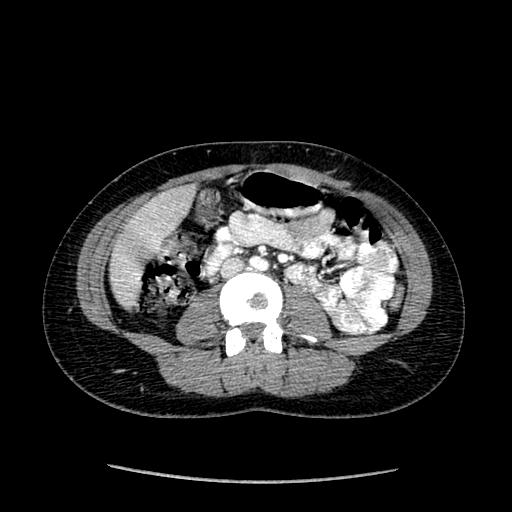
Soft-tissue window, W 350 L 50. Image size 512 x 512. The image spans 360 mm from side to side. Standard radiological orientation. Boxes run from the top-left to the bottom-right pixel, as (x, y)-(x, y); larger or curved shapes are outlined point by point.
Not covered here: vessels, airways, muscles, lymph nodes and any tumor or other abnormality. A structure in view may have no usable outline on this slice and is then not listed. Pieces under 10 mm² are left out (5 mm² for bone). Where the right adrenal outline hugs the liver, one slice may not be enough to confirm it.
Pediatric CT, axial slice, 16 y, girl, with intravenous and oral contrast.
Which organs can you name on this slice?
Liver, stomach, duodenum, small intestine and large intestine.
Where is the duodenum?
Outline (222, 244) (231, 245) (233, 251) (230, 255) (223, 259) (218, 271) (214, 275) (209, 276) (205, 270) (206, 260) (210, 252) (215, 247); 2.6 cm².
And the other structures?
Liver: outline (191, 183) (197, 186) (188, 211) (145, 262) (135, 305) (132, 309) (125, 309) (114, 295) (109, 273) (111, 255) (120, 235) (133, 215) (151, 198) (168, 189); 23.5 cm²
Stomach: outline (258, 169) (271, 170) (312, 184) (323, 194) (323, 204) (317, 211) (300, 216) (269, 215) (251, 208) (242, 197) (240, 185) (245, 175); 14.9 cm²
Small intestine: outline (325, 208) (334, 210) (331, 233) (340, 241) (366, 248) (377, 247) (384, 241) (397, 256) (393, 290) (383, 302) (387, 321) (371, 333) (349, 335) (339, 331) (315, 296) (294, 285) (283, 273) (287, 267) (302, 262) (315, 268) (322, 283) (337, 286) (342, 274) (353, 263) (337, 261) (336, 250) (327, 246) (319, 259) (309, 260) (267, 244) (238, 247) (227, 241) (213, 242) (216, 232) (235, 211) (287, 222) (314, 216); 49.4 cm²
Large intestine: outline (207, 185) (227, 192) (228, 212) (226, 220) (211, 235) (203, 257) (203, 274) (193, 298) (167, 317) (142, 312) (139, 300) (145, 268) (169, 237) (191, 218) (198, 193); (331, 194)-(383, 246); outline (399, 274) (401, 274) (404, 282) (404, 296) (397, 311) (394, 314) (391, 314) (388, 309) (388, 305) (394, 295) (396, 289) (396, 282); 40.3 cm²
Bones: outline (240, 274) (260, 274) (275, 282) (279, 287) (281, 310) (275, 321) (281, 330) (281, 350) (277, 353) (265, 348) (262, 336) (265, 325) (258, 321) (237, 325) (245, 344) (240, 351) (233, 355) (226, 352) (226, 334) (234, 326) (221, 311) (220, 293) (222, 287) (229, 280) with a hole (257, 292) (262, 293) (267, 300) (264, 307) (253, 308) (249, 303) (249, 299); (306, 336)-(316, 341)
Skin surface: outline (264, 140) (320, 144) (353, 155) (394, 180) (430, 218) (455, 263) (465, 310) (461, 347) (445, 378) (427, 395) (401, 409) (368, 417) (337, 419) (269, 411) (216, 417) (150, 417) (114, 408) (84, 392) (55, 361) (42, 321) (46, 276) (56, 249) (74, 219) (110, 181) (156, 154) (192, 144)